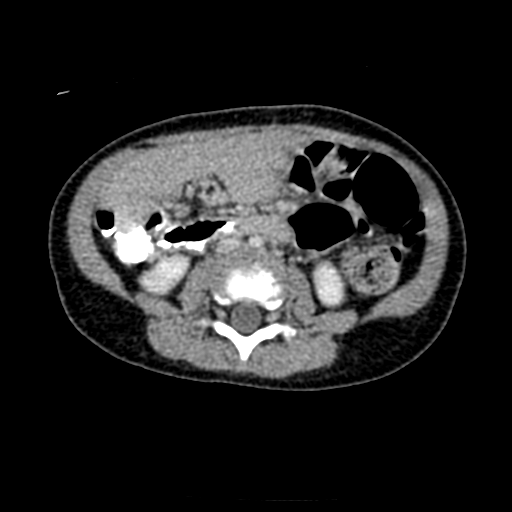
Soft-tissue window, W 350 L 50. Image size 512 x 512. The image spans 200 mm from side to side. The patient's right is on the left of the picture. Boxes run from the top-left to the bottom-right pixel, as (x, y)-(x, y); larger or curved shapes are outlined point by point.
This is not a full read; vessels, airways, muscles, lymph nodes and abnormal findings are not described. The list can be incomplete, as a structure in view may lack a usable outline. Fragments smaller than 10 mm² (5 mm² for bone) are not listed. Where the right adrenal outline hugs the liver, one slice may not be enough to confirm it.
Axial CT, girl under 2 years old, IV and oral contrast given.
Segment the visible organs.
- Large intestine: outline (97, 206) (114, 209) (118, 220) (127, 225) (137, 224) (152, 208) (156, 206) (162, 207) (167, 213) (168, 221) (153, 240) (153, 255) (137, 265) (129, 265) (123, 262) (115, 253) (110, 242) (94, 225) (93, 214); outline (313, 199) (331, 201) (344, 206) (352, 214) (356, 223) (356, 231) (351, 237) (324, 254) (308, 253) (298, 249) (285, 224) (285, 217) (290, 211) (301, 203); outline (375, 151) (397, 160) (412, 176) (423, 203) (426, 228) (406, 254) (397, 283) (384, 294) (367, 295) (355, 291) (348, 284) (340, 267) (340, 257) (346, 247) (370, 244) (381, 234) (358, 210) (352, 195) (354, 172)
- Small intestine: outline (259, 131) (314, 134) (366, 147) (369, 150) (350, 176) (349, 193) (354, 208) (373, 228) (372, 237) (361, 235) (356, 216) (344, 204) (317, 196) (308, 197) (287, 210) (283, 217) (287, 241) (264, 233) (249, 233) (214, 240) (202, 254) (174, 249) (155, 259) (156, 241) (170, 224) (168, 209) (162, 204) (153, 204) (139, 220) (129, 223) (121, 219) (114, 206) (103, 204) (99, 199) (107, 178) (124, 162) (144, 151)
- Right kidney: (138, 254)-(189, 294)
- Left kidney: (312, 260)-(345, 307)
- Bones: outline (216, 322) (221, 322) (229, 326) (238, 334) (245, 337) (250, 336) (256, 331) (270, 326) (272, 324) (287, 326) (294, 330) (295, 332) (293, 334) (285, 335) (283, 331) (279, 331) (273, 337) (261, 340) (252, 348) (246, 359) (243, 360) (240, 357) (240, 352) (235, 344) (228, 337) (216, 331) (214, 327) (214, 324); (227, 270)-(281, 309)
- Skin surface: outline (272, 104) (330, 106) (376, 122) (409, 143) (445, 181) (463, 222) (466, 261) (455, 304) (437, 338) (416, 359) (389, 375) (357, 385) (317, 391) (280, 391) (181, 379) (132, 365) (97, 347) (67, 316) (50, 266) (49, 219) (54, 201) (66, 180) (101, 147) (146, 124) (198, 111)